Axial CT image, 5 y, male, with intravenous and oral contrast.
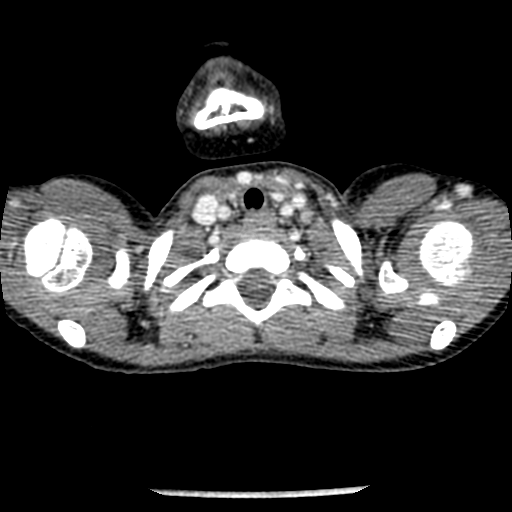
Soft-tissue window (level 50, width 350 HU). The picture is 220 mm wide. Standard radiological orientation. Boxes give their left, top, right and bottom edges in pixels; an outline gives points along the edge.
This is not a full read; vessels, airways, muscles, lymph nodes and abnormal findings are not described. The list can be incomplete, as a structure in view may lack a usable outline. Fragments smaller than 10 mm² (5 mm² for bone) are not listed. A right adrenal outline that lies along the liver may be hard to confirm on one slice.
Anatomy:
Spinal canal: left=240, top=272, right=272, bottom=302
Esophagus: left=243, top=209, right=277, bottom=228
Bones: outline (51, 218) (58, 220) (66, 231) (71, 228) (80, 231) (87, 239) (92, 252) (81, 280) (59, 293) (48, 291) (44, 287) (42, 275) (34, 276) (28, 273) (24, 249) (28, 233) (39, 223); left=58, top=320, right=85, bottom=347; left=108, top=249, right=129, bottom=288; outline (168, 231) (172, 232) (172, 241) (167, 256) (151, 285) (146, 289) (144, 284) (148, 270) (148, 255) (150, 248) (157, 238); outline (216, 247) (218, 249) (219, 255) (216, 261) (212, 263) (204, 263) (194, 267) (172, 286) (166, 286) (163, 284) (164, 279) (179, 267) (192, 264) (201, 260); outline (212, 274) (215, 276) (214, 278) (204, 288) (194, 302) (180, 311) (172, 311) (170, 309) (172, 303) (183, 291) (206, 276); left=194, top=88, right=263, bottom=129; outline (235, 278) (238, 279) (234, 284) (243, 302) (256, 311) (262, 310) (268, 305) (276, 290) (277, 283) (284, 278) (306, 292) (309, 295) (311, 302) (309, 305) (300, 303) (283, 305) (273, 314) (257, 324) (231, 304) (224, 303) (212, 306) (205, 306) (203, 304) (203, 298) (207, 292) (215, 289) (224, 280) (232, 280); left=225, top=239, right=289, bottom=274; left=294, top=247, right=305, bottom=259; outline (300, 273) (307, 275) (333, 292) (342, 301) (343, 307) (339, 309) (332, 309) (320, 303) (316, 299) (308, 285) (300, 278); left=328, top=266, right=354, bottom=287; outline (335, 220) (338, 220) (349, 226) (357, 236) (361, 254) (360, 267) (362, 272) (360, 275) (347, 258) (337, 240) (333, 228) (333, 222); left=379, top=262, right=407, bottom=293; left=419, top=293, right=437, bottom=304; outline (442, 222) (454, 222) (462, 225) (469, 232) (472, 241) (471, 250) (466, 258) (466, 266) (464, 268) (466, 271) (463, 274) (463, 279) (450, 285) (444, 284) (433, 277) (420, 259) (422, 240) (434, 226); left=430, top=320, right=455, bottom=349
Skin surface: outline (217, 52) (243, 60) (274, 84) (285, 121) (282, 153) (290, 161) (335, 182) (345, 182) (380, 165) (412, 164) (478, 182) (504, 202) (510, 209) (510, 302) (482, 336) (440, 363) (400, 372) (348, 372) (246, 363) (181, 373) (125, 374) (97, 369) (74, 360) (44, 344) (13, 320) (1, 304) (0, 281) (0, 230) (4, 211) (1, 207) (8, 196) (27, 184) (66, 174) (85, 174) (112, 182) (146, 204) (164, 202) (196, 168) (176, 122) (180, 95) (199, 64)